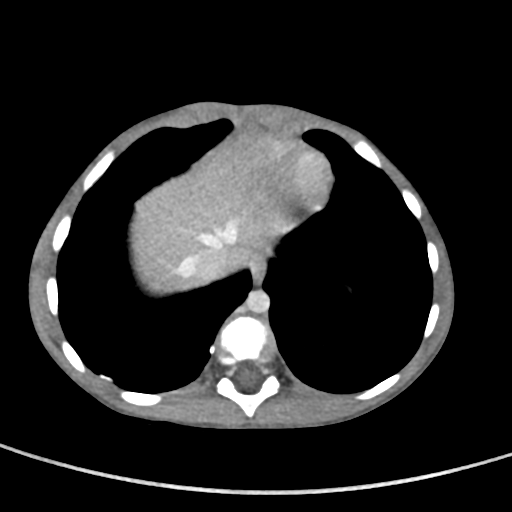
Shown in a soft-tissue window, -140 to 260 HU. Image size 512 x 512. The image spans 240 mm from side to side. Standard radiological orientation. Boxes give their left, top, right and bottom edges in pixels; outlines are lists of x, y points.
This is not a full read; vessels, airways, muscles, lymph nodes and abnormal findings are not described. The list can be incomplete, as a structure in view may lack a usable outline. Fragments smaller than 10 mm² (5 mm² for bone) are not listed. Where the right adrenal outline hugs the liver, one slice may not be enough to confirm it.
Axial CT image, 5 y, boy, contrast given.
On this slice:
Spinal canal at left=232, top=361, right=264, bottom=392. Right lung: outline (222, 121) (227, 122) (229, 128) (214, 143) (177, 171) (151, 184) (128, 205) (119, 231) (116, 256) (124, 287) (134, 300) (144, 306) (161, 307) (246, 274) (249, 288) (219, 324) (207, 345) (207, 358) (192, 379) (160, 391) (129, 389) (111, 375) (93, 369) (66, 335) (60, 318) (58, 289) (62, 249) (86, 195) (132, 147) (159, 130) (191, 130). Left lung at outline (309, 132) (325, 132) (338, 138) (378, 170) (403, 201) (425, 243) (431, 298) (419, 343) (395, 372) (356, 391) (328, 391) (301, 379) (282, 354) (270, 321) (272, 298) (264, 284) (274, 265) (316, 270) (322, 276) (326, 295) (337, 304) (350, 306) (364, 298) (378, 269) (358, 248) (334, 241) (312, 241) (307, 233) (328, 207) (336, 186) (334, 165) (322, 148) (306, 138). Heart: outline (267, 132) (293, 136) (326, 158) (331, 170) (332, 183) (327, 198) (319, 210) (310, 212) (304, 206) (296, 189) (280, 166) (272, 144) (262, 134). Esophagus at left=249, top=254, right=266, bottom=284. Liver at outline (241, 129) (258, 134) (271, 145) (278, 165) (301, 203) (303, 214) (300, 221) (273, 241) (269, 253) (254, 253) (245, 266) (235, 271) (183, 291) (146, 293) (134, 277) (129, 255) (129, 230) (136, 201) (185, 172). Bones at left=46, top=278, right=57, bottom=314; left=53, top=216, right=69, bottom=250; left=62, top=342, right=84, bottom=371; left=84, top=152, right=113, bottom=189; left=122, top=392, right=160, bottom=405; outline (271, 376) (273, 376) (279, 384) (277, 390) (275, 393) (265, 398) (256, 407) (251, 416) (247, 415) (242, 408) (233, 400) (218, 392) (217, 384) (221, 379) (226, 378) (232, 383) (234, 389) (238, 393) (244, 395) (254, 395) (259, 392) (263, 383); left=221, top=318, right=267, bottom=363; left=354, top=141, right=380, bottom=165; outline (394, 375) (398, 375) (399, 377) (387, 389) (370, 398) (361, 399) (358, 397); left=403, top=190, right=420, bottom=217; left=425, top=305, right=438, bottom=336; left=428, top=243, right=438, bottom=271. Skin surface at outline (196, 102) (283, 104) (350, 128) (368, 139) (420, 198) (447, 253) (453, 283) (453, 312) (446, 336) (435, 355) (406, 387) (389, 400) (359, 416) (330, 425) (197, 431) (137, 419) (111, 409) (76, 383) (46, 350) (32, 321) (28, 281) (34, 250) (50, 217) (92, 160) (120, 134) (149, 118).